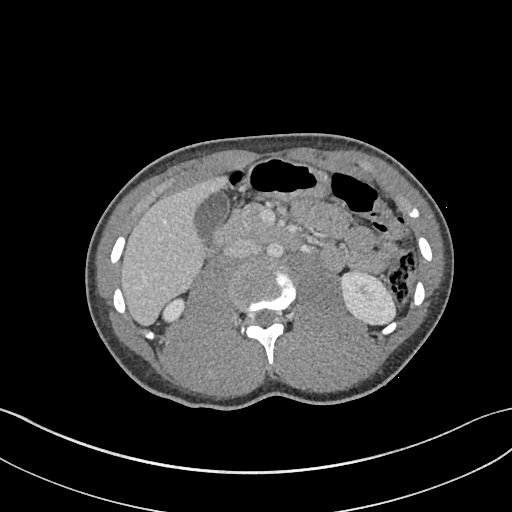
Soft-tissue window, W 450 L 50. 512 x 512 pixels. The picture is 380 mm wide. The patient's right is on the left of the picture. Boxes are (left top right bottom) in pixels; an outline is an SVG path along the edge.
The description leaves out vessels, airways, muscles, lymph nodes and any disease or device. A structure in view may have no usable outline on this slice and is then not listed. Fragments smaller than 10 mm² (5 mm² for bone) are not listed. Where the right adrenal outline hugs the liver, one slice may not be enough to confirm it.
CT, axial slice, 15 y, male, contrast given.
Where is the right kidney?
Outline M178 298L184 300L185 304L183 310L175 321L168 323L162 317L164 308L168 303Z.
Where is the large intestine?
Outline M235 169H243L244 176L240 186L236 189H233L229 186L227 178L228 174Z; outline M333 171L350 174L376 187L390 208L411 230L417 268L411 295L402 308L397 306L384 282L397 247L379 235L366 219L356 215L332 197L329 179Z.
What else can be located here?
Liver: outline M221 175L225 176V183L208 192L191 213L192 232L202 251V260L192 283L184 292L168 300L152 323H139L128 309L122 286L124 255L132 231L159 200Z
Gallbladder: outline M215 190H219L226 195L229 202V209L214 232L213 242L210 244H205L198 239L194 232L192 225V216L197 205L208 194Z
Duodenum: outline M229 218H240L288 231L299 237L301 240L300 246L293 251L285 248L278 241H271L262 244L252 239L243 237H236L223 245H217L215 243L217 231Z
Pancreas: outline M251 202L259 203L263 207L259 213L261 218L260 220L257 221L240 216L230 215L234 209L242 208Z
Stomach: outline M269 157L288 158L322 170L327 175L325 193L320 197L297 199H269L256 195L246 185V173L253 164Z
Spinal canal: outline M261 309H269L273 312L274 320L271 324L262 326L255 322L254 314L256 311Z
Small intestine: outline M302 200H319L333 204L365 224L378 237L392 244L395 250L384 270L379 275L347 266L336 273L329 271L320 259V251L331 235L298 221L289 211L291 202Z
Left kidney: outline M350 271L367 273L384 286L395 307V314L389 322L371 325L359 320L348 310L342 296L340 278L344 273Z
Bones: outline M120 237L124 239L123 248L119 258L115 262H112L111 253L116 241Z; outline M117 289L121 292L124 301L125 308L122 312L116 309L113 301V297Z; (146 333 152 337); outline M274 323H280L283 326V330L274 342L273 360L270 363L268 361L266 349L264 346L257 339L249 337L246 333V330L251 325H257L262 329H266Z; outline M278 274L284 275L290 281L291 285L295 290L294 298L286 307L280 310L262 308L259 310L250 311L249 308L253 303H257L263 300L271 301L278 298L282 294L283 288L276 279Z; (383 323 395 333); (410 209 418 217); outline M418 283H421L423 287L424 297L419 304H416L414 302V294Z; outline M420 238H423L429 245L431 250V259L429 260L422 255L419 246Z
Skin surface: outline M295 133L333 134L370 144L404 166L433 199L447 225L453 251L451 288L437 323L391 379L366 395L340 403H306L273 396L237 409H213L184 405L152 393L130 377L112 356L90 314L86 296V259L100 218L132 177L169 152L209 140Z